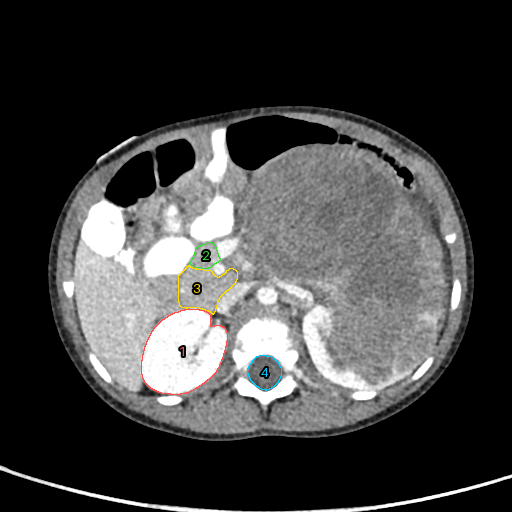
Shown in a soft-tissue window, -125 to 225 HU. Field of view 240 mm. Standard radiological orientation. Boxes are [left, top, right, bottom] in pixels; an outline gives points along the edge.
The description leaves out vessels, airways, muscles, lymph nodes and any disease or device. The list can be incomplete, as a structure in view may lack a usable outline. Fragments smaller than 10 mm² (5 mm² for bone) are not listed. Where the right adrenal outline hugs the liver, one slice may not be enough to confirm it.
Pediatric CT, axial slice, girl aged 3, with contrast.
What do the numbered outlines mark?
1: right kidney
2: pancreas
3: duodenum
4: spinal canal
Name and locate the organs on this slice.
The spinal canal is at outline 259,355 273,357 281,367 281,376 278,382 273,387 266,390 256,386 250,380 247,373 247,368 249,364 256,356. The liver is at outline 83,240 95,252 143,280 156,296 156,318 139,358 141,387 138,391 121,385 111,375 92,351 82,330 75,293 75,262. Pancreas: outline 207,242 212,242 215,245 220,260 208,268 195,267 191,265 189,262 194,254 195,248. Duodenum at outline 188,265 197,269 211,270 218,277 229,268 233,268 237,271 235,283 219,298 213,314 198,307 186,308 179,305 178,275. Small intestine: outline 217,127 224,130 224,152 228,162 253,173 239,207 240,232 217,241 204,241 193,248 176,275 179,309 158,319 158,295 137,272 134,238 139,210 154,195 164,207 182,200 171,188 196,167 198,151 190,137. Large intestine: outline 178,137 191,141 196,161 169,187 157,191 139,205 132,239 135,250 133,273 79,238 84,219 89,207 100,200 104,187 121,164 147,148; outline 262,114 282,114 316,122 389,150 412,168 416,179 415,192 412,193 405,187 380,156 343,144 317,142 299,145 272,157 253,171 237,166 227,155 226,127 237,120. Right kidney: outline 184,309 204,310 210,314 211,326 224,327 227,332 225,350 216,372 204,383 186,393 161,393 150,388 142,378 144,346 151,331 162,319. Left kidney: outline 312,145 348,147 381,159 420,210 443,252 447,301 435,346 409,374 382,389 342,387 318,371 306,347 301,326 303,315 317,300 315,294 301,284 267,273 253,261 249,252 241,210 255,175 276,157. Skeleton: [64, 282, 73, 295]; [91, 356, 109, 379]; [160, 396, 179, 405]; outline 255,319 274,320 286,327 290,347 297,354 293,366 290,369 286,368 274,356 266,353 254,357 245,367 237,366 233,353 242,346 238,339 238,334 247,323; outline 286,377 290,377 294,382 294,386 291,391 286,395 276,397 266,403 263,403 253,396 243,395 236,388 236,383 243,378 258,389 262,391 267,391 275,387; [354, 391, 374, 399]; [414, 360, 430, 377]; [452, 283, 459, 306]. The outer skin contour is at outline 286,106 341,110 369,118 412,140 439,165 461,205 473,250 473,299 459,346 439,378 420,397 400,411 348,433 327,437 261,436 206,441 166,433 134,421 111,407 84,380 58,333 48,289 48,256 58,217 70,193 90,167 131,138 200,116.